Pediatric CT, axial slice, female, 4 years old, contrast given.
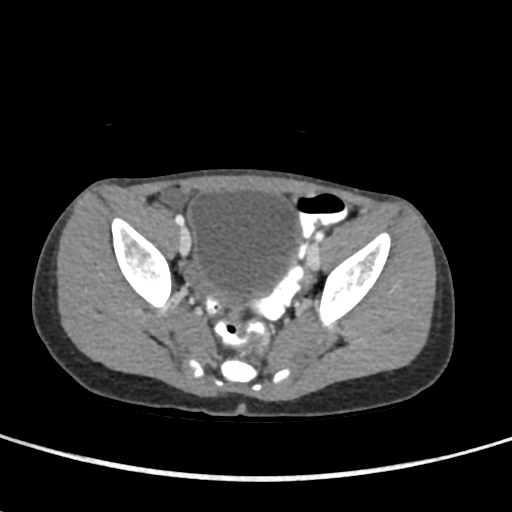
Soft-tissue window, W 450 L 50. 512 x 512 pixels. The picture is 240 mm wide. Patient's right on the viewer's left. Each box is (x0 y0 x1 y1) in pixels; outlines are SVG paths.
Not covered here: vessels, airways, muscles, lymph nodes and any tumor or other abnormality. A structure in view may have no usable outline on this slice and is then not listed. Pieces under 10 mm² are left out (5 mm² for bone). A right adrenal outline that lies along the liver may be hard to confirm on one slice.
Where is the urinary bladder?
Outline M216 187L267 189L287 199L297 213L299 231L293 258L282 277L265 293L256 296L224 293L210 284L194 263V233L188 223V207L197 194Z; about 22.1 cm² on this slice.
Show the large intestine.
At (203 294 226 316); outline M325 191L334 192L345 200L347 214L340 221L315 229L304 257L302 286L291 300L288 309L279 318L271 321L253 311L250 302L254 298H260L271 292L283 279L296 257L301 238V222L298 209L293 202L294 196L300 193Z; about 8.6 cm² on this slice.
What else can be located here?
- Rectum: outline M232 310H239L242 320L258 319L266 324L270 335L267 347L262 355L257 354L251 349L230 347L222 343L216 337L213 332L215 324L225 319L228 313Z; about 3.7 cm² on this slice
- Gonad (ovary): (186 267 208 291)
- Skeleton: outline M115 218L126 222L165 259L171 283L165 308L156 307L141 296L122 273L113 245L112 222Z; (190 360 202 376); outline M232 360L243 362L249 365L255 371V375L247 381H234L227 378L222 372V365L225 362Z; (274 369 289 382); outline M382 233L389 236L390 246L376 280L351 309L332 322L331 326L325 325L320 317L319 307L328 276L342 262Z
- Outer skin contour: outline M213 168L292 172L332 184L389 194L411 204L439 241L453 284V346L438 378L395 407L328 419L222 417L144 407L102 397L76 382L44 345L32 314L36 266L53 225L67 206L96 182Z